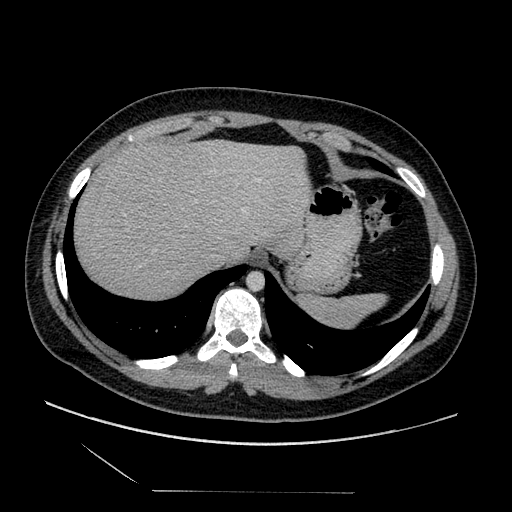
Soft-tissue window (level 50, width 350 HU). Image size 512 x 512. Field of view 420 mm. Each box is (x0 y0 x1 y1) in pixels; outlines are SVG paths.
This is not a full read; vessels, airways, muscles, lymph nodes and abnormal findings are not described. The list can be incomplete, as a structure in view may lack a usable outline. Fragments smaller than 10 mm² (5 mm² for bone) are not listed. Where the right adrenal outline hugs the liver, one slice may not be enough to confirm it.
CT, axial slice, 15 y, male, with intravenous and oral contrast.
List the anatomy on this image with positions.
Right lung: outline M70 217L73 251L79 267L90 282L120 298L141 302L173 300L213 272L237 266H243L245 270L215 294L201 332L188 345L161 357H136L102 340L82 320L72 301L64 262V235Z
Liver: outline M211 139L293 145L303 151L310 196L302 220L303 243L296 256L287 259L266 247L253 245L244 260L214 269L176 295L162 300L133 299L94 282L80 265L73 230L78 200L95 168L109 153L124 144H177Z
Vertebral canal: (227 329 247 345)
Esophagus: (249 252 265 266)
Left lung: outline M268 273L291 303L318 324L333 330H368L383 326L399 320L423 294L426 299L413 326L378 359L354 371L324 375L301 367L276 342L266 316Z; (371 160 387 172)
Stomach: outline M326 184L347 190L359 208L362 229L351 258V273L346 284L336 291L317 293L294 290L288 286V266L306 244V212L313 192Z
Spleen: (294 293 388 329)
Large bowel: (363 190 405 242)
Bone: (56 253 66 296); outline M87 168L89 170V175L86 181L77 193L74 196H71L70 188L72 183L76 176L81 171Z; (137 356 176 369); outline M234 289L243 290L256 300L261 320L258 332L259 340L269 349L275 359L274 361H264L249 350L229 352L224 349H220L206 360L198 358L200 350L216 331L214 322L218 300L226 292Z with a hole M232 329H241L248 336V340L237 348L225 338L226 334Z; (229 364 237 375); outline M285 356L289 358L303 371V375L295 376L286 369L283 363Z; outline M415 329L416 332L414 337L398 355L378 369L366 373L376 366L406 335Z; outline M399 169L408 170L418 179L424 191V194L422 196L419 195L400 175L398 172Z; (431 246 443 283)
Body surface (skin): outline M201 86L254 88L349 102L390 118L425 147L443 174L465 220L477 269L475 296L467 326L453 355L439 372L388 401L351 415L312 423L261 425L180 417L137 405L97 385L56 358L42 344L28 312L24 260L32 218L49 180L64 159L115 112L153 94Z